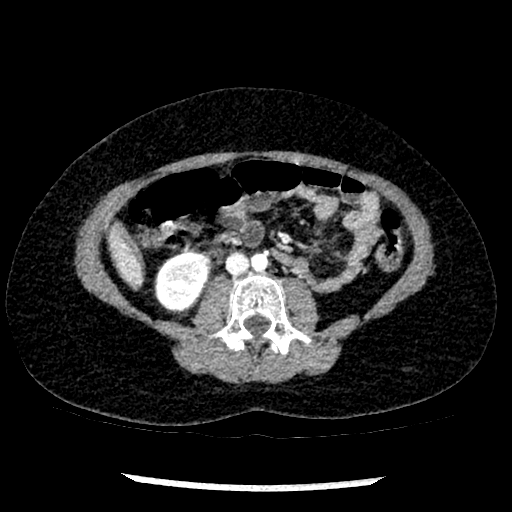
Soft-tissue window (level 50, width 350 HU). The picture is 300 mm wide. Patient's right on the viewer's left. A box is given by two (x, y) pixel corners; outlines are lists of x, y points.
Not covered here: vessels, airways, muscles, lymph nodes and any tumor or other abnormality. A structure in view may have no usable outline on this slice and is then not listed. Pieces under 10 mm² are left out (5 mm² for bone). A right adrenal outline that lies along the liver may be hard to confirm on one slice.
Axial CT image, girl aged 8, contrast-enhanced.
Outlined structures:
[{"structure": "liver", "location": ["outline (113, 220) (119, 220) (122, 223) (143, 260) (144, 276) (141, 286) (137, 291) (131, 289) (123, 281) (108, 253) (106, 235) (108, 227)"]},
{"structure": "large bowel", "location": ["outline (201, 166) (215, 168) (220, 177) (196, 216) (201, 227) (197, 240) (188, 249) (173, 252) (139, 247) (132, 237) (133, 226) (126, 214) (129, 199) (160, 176)", "outline (386, 206) (395, 210) (403, 221) (405, 253) (400, 268) (393, 274) (386, 274) (379, 270) (375, 265) (373, 258) (376, 248) (384, 237) (381, 222) (381, 211)"]},
{"structure": "right kidney", "location": ["outline (185, 252) (199, 252) (208, 256) (212, 262) (211, 271) (197, 302) (186, 311) (174, 312) (166, 309) (158, 302) (155, 293) (156, 276) (167, 260)"]},
{"structure": "small bowel", "location": ["outline (243, 158) (312, 165) (361, 180) (379, 192) (381, 236) (354, 280) (333, 293) (316, 292) (268, 249) (273, 246) (290, 256) (304, 255) (315, 276) (334, 276) (346, 265) (354, 236) (340, 222) (342, 214) (350, 206) (346, 203) (338, 207) (323, 236) (314, 234) (315, 219) (311, 213) (314, 205) (306, 199) (295, 197) (258, 213) (253, 218) (263, 221) (266, 230) (263, 239) (253, 248) (246, 246) (235, 230) (215, 225) (214, 216) (206, 211) (205, 203) (232, 164)"]},
{"structure": "bone", "location": ["outline (248, 277) (266, 277) (279, 286) (287, 320) (293, 328) (306, 336) (308, 341) (294, 338) (290, 341) (285, 353) (276, 351) (272, 348) (272, 341) (265, 335) (271, 325) (270, 319) (263, 314) (251, 314) (243, 321) (244, 327) (250, 334) (243, 341) (243, 347) (232, 349) (226, 344) (218, 333) (232, 317) (230, 297) (235, 290) (235, 284)"]},
{"structure": "body surface (skin)", "location": ["outline (230, 87) (289, 89) (357, 108) (398, 133) (450, 184) (481, 235) (497, 298) (495, 322) (486, 348) (474, 367) (454, 385) (413, 405) (347, 419) (307, 419) (254, 411) (200, 425) (159, 427) (112, 419) (76, 408) (51, 394) (32, 376) (10, 325) (5, 290) (16, 247) (39, 202) (75, 159) (120, 126) (165, 104)"]}]